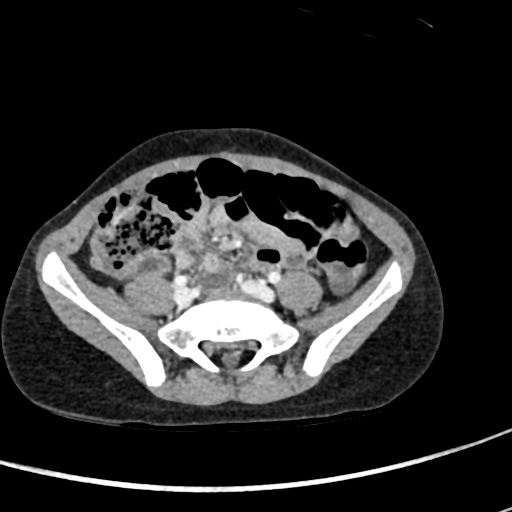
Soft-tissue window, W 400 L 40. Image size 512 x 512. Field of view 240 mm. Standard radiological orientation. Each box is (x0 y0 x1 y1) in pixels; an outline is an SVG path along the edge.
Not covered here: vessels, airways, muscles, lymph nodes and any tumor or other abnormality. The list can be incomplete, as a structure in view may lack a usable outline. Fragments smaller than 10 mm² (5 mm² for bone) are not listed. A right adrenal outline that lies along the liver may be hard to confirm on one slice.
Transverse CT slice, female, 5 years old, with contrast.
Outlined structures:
- Small intestine: outline M167 252H169L172 264V267L169 272L165 274H152L127 279H118L124 276L132 268L134 264L143 256L149 253L165 254Z; outline M210 156H221L247 168L314 179L341 198L358 228L359 237L345 244L335 237L323 239L315 248L313 261L305 269L241 272L234 276L228 287L203 291L197 284L209 273L204 263L207 252L231 264L243 262L251 254V246L245 239L226 233L213 234L210 228L202 236L205 247L191 252L193 264L175 274V257L171 251L176 239L182 228L208 206L195 167Z
- Large intestine: outline M186 168L193 171L206 206L181 226L173 245L162 252L142 254L117 278L93 267L90 264V235L103 203L117 192L138 186L156 174Z; outline M328 239H336L343 247L357 239L364 242L368 249L367 266L363 275L355 287L344 294L336 293L331 289V281L328 273L316 260L318 248Z
- Skeleton: outline M52 253L57 255L76 286L92 304L113 320L135 330L146 339L161 361L164 372L161 383L158 385L148 384L138 361L121 340L97 317L44 280L42 268L46 258Z; outline M215 300L258 304L292 327L297 332V338L286 349L267 356L248 370L244 368L261 347L258 340L204 339L198 343V348L215 366L214 371L179 354L160 338L159 331L189 309Z; outline M392 264H396L399 268L401 275L400 288L365 315L340 339L329 354L319 373L316 375L307 373L304 368V363L315 339L355 311L377 288Z
- Outer skin contour: outline M230 127L264 130L299 144L389 201L409 218L429 251L443 302L441 337L428 367L405 392L376 411L293 421L183 427L106 425L57 415L32 403L1 362L0 321L1 303L34 234L106 168L140 143L175 130Z